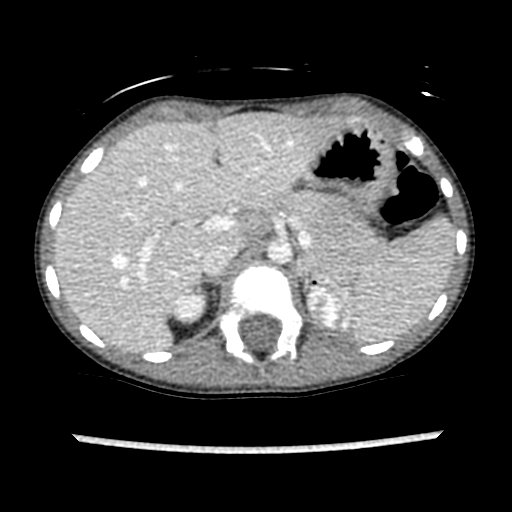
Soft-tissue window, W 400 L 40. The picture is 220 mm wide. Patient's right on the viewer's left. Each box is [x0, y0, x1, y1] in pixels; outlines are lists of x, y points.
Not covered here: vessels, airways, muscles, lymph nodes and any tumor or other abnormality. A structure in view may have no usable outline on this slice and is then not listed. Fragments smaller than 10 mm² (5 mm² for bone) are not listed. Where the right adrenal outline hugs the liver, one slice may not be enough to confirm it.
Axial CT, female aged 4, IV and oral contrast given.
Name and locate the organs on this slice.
Liver: outline 255,112 302,116 359,113 362,119 341,131 311,159 287,196 225,266 201,277 181,297 167,321 171,337 165,347 139,351 109,344 76,315 61,284 57,239 67,201 87,176 129,134 140,128 164,123 210,123
Right kidney: [175, 292, 206, 324]
Vertebral canal: [240, 313, 281, 350]
Pancreas: outline 298,191 346,202 361,214 377,241 375,253 361,272 341,263 289,211 287,201
Small bowel: outline 312,246 318,246 333,256 354,279 351,293 353,321 345,329 330,329 315,320 309,313 304,295 297,285 295,267 298,255 305,248
Stomach: outline 360,124 379,129 391,142 393,176 386,192 378,197 364,197 310,185 306,178 320,154 339,136
Spleen: outline 436,212 447,219 453,234 450,266 437,298 421,320 405,331 377,341 357,338 354,335 356,294 364,270 376,255 415,234
Large bowel: outline 398,147 409,150 426,166 437,180 443,199 439,208 422,225 398,237 389,238 378,231 376,213 393,186 396,172 395,152
Bone: [45, 266, 59, 297]; [49, 202, 61, 227]; [80, 325, 104, 347]; [81, 148, 102, 172]; [144, 351, 171, 362]; outline 251,266 274,268 287,279 292,306 301,319 295,337 293,358 288,350 272,358 278,350 277,343 282,331 282,321 260,310 250,312 245,308 237,322 237,332 243,344 242,351 252,360 246,361 226,348 227,340 220,323 222,317 229,312 233,310 236,314 240,312 242,306 240,304 235,306 235,302 231,300 234,297 232,290 240,274; [361, 341, 393, 354]; [405, 137, 423, 155]; [429, 294, 446, 319]; [441, 178, 452, 196]; [456, 230, 466, 253]
Body surface (skin): outline 332,92 373,96 407,116 442,153 466,195 475,240 471,275 456,310 428,344 384,373 344,385 302,393 214,396 161,389 114,373 90,359 64,335 50,316 38,287 34,263 36,225 45,198 60,173 103,126 130,105 163,94 269,98